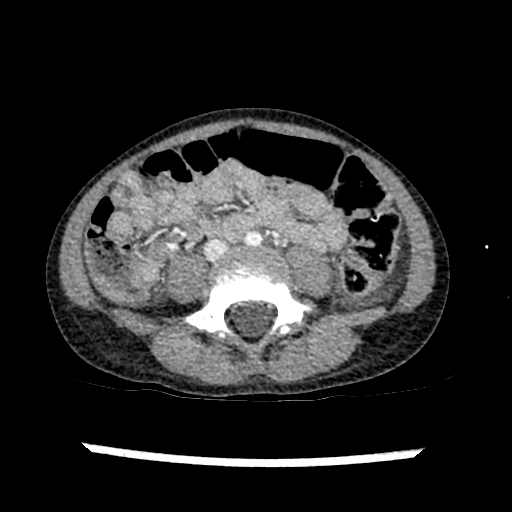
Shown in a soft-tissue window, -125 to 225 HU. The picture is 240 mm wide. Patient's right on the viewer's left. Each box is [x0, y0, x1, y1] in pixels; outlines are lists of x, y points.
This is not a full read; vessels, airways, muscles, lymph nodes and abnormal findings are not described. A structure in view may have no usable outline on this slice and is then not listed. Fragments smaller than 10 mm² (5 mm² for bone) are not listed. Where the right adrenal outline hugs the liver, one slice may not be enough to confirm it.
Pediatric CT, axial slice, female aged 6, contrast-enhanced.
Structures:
- Small bowel: outline 232,127 240,128 233,158 265,178 293,180 320,192 330,206 342,213 345,240 334,252 319,252 290,241 271,227 258,227 246,231 236,243 209,236 192,243 186,239 187,231 181,226 165,225 139,245 147,246 155,238 171,234 180,235 183,241 166,242 172,253 160,270 158,282 152,288 146,288 136,272 132,245 113,237 108,230 118,208 110,194 115,180 150,152
- Large bowel: outline 105,193 116,204 109,218 107,232 111,237 131,246 135,273 150,295 149,301 140,306 124,306 103,296 92,283 86,267 83,251 86,224 94,205; outline 249,127 340,145 356,153 385,184 401,218 401,229 391,273 371,293 358,298 349,297 338,279 333,257 347,238 346,218 340,209 332,206 318,189 307,183 262,175 236,159 240,134
- Bone: outline 241,270 253,276 266,276 274,284 286,286 291,297 305,307 301,318 290,323 287,330 283,332 275,326 278,312 273,303 262,299 243,299 230,304 225,309 223,313 225,330 209,331 190,323 188,318 208,303 210,294 218,282 224,277 236,275
- Body surface (skin): outline 234,108 288,110 326,122 387,160 425,200 445,242 449,264 448,290 435,329 423,346 399,366 365,381 310,393 204,399 103,372 80,357 64,338 48,298 46,261 53,234 69,204 101,169 157,132 193,116